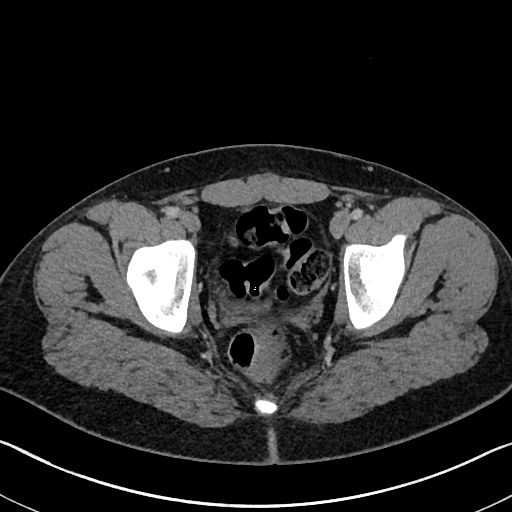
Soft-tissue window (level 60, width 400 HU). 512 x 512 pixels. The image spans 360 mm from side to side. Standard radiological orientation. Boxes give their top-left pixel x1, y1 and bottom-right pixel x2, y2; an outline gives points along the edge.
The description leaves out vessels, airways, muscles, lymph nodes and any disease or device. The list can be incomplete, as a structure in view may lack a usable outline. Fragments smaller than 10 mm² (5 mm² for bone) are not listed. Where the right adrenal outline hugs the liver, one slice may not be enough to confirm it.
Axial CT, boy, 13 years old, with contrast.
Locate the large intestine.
Outline [282, 203, 308, 213, 308, 226, 303, 233, 313, 240, 315, 246, 328, 251, 333, 259, 327, 278, 312, 295, 298, 296, 291, 292, 288, 302, 280, 302, 270, 296, 253, 299, 230, 296, 225, 282, 216, 273, 219, 262, 224, 258, 247, 261, 267, 254, 276, 263, 268, 287, 274, 290, 277, 284, 286, 283, 287, 272, 281, 268, 283, 257, 269, 245, 261, 250, 246, 246, 234, 230, 237, 218, 254, 206, 265, 204, 272, 209].
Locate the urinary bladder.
Outline [221, 290, 226, 290, 227, 295, 230, 298, 241, 301, 270, 299, 272, 301, 270, 312, 266, 316, 246, 316, 234, 314, 229, 311, 220, 300, 218, 293]; x1=241 y1=206 x2=250 y2=212.
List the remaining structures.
- Small intestine: x1=227 y1=235 x2=239 y2=247
- Rectum: outline [261, 322, 280, 325, 289, 336, 293, 346, 289, 363, 281, 374, 268, 385, 256, 383, 244, 377, 228, 358, 228, 347, 233, 335, 242, 328]
- Skeleton: outline [169, 240, 185, 240, 191, 244, 194, 252, 185, 323, 179, 331, 169, 331, 151, 323, 141, 311, 126, 278, 128, 265, 138, 249]; x1=257 y1=400 x2=275 y2=412; outline [397, 235, 404, 237, 403, 275, 393, 302, 378, 320, 366, 327, 356, 327, 350, 319, 346, 298, 344, 280, 346, 249, 353, 244, 383, 246]
- Outer skin contour: outline [240, 144, 304, 146, 375, 162, 438, 190, 483, 222, 511, 255, 510, 392, 458, 421, 388, 449, 325, 463, 254, 467, 178, 459, 118, 445, 82, 433, 1, 391, 0, 275, 24, 245, 68, 208, 127, 174, 175, 156]